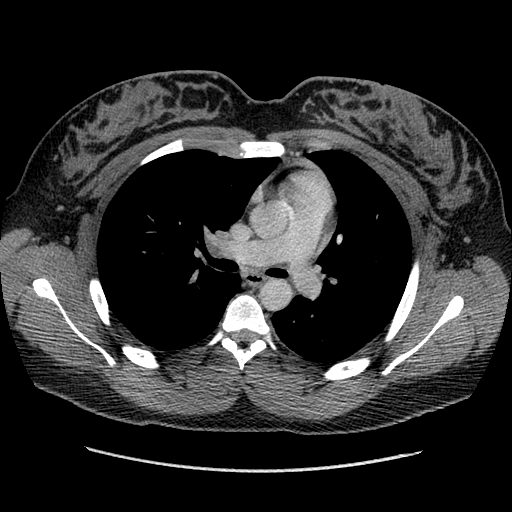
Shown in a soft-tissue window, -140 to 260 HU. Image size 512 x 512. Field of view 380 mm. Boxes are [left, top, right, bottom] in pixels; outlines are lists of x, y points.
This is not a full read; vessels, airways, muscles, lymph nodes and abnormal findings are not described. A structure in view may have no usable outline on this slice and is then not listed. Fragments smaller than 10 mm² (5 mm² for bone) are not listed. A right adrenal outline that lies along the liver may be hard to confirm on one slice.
Axial CT image, female, 14 years old, IV and oral contrast given.
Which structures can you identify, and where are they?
| Label | Position |
|---|---|
| Vertebral canal | outline 240,329 246,329 250,331 254,335 254,337 247,343 239,343 234,338 234,333 |
| Right lung | outline 187,150 205,150 234,160 254,159 255,188 239,217 226,229 212,230 202,223 204,248 199,247 197,240 193,247 193,255 217,272 224,270 213,266 208,256 230,260 235,269 231,273 239,277 238,289 227,301 217,324 204,337 183,347 163,349 139,339 112,310 98,270 98,238 108,205 139,168 168,154 with a hole 147,213 156,221 155,225 148,219 with a hole 158,228 160,230 156,234 143,233 147,229 with a hole 197,267 200,269 197,282 202,290 194,284 183,288 |
| Left lung | outline 326,150 339,150 354,156 384,182 407,222 411,258 403,292 383,327 346,357 317,361 301,355 280,338 274,326 274,315 297,296 313,302 322,293 326,281 333,286 338,282 336,277 325,273 318,262 332,239 337,246 344,239 340,231 336,232 340,215 338,196 325,171 309,157 313,152; [275, 269, 285, 277] |
| Heart | outline 296,162 312,164 327,180 334,201 333,231 324,244 303,261 265,269 245,267 238,260 233,246 236,226 261,185 283,166 |
| Esophagus | outline 249,274 261,275 265,277 265,281 258,285 247,284 244,278 |
| Right breast | outline 174,72 210,73 227,79 247,97 249,114 239,119 168,128 144,135 104,161 57,210 42,210 27,200 24,180 30,158 67,113 115,86 |
| Left breast | outline 322,78 349,79 393,88 425,100 453,119 475,139 497,177 501,192 498,212 477,223 451,221 440,214 424,186 382,149 344,131 290,125 287,101 291,94 305,82 |
| Bone | outline 40,278 45,279 50,284 60,306 76,329 93,344 99,346 104,350 113,359 114,363 110,365 104,355 97,348 80,337 71,328 59,307 53,300 47,297 42,297 36,293 33,288 33,282 34,280; outline 93,281 99,283 103,292 107,304 108,323 105,323 101,319 92,300 89,290 90,284; outline 126,346 138,348 141,350 147,350 153,356 153,359 157,365 154,368 147,368 134,363 123,352 123,349; outline 177,140 181,141 181,149 165,153 149,161 142,162 144,158 152,152; [210, 332, 221, 343]; outline 246,295 252,297 261,309 264,321 269,328 269,330 264,334 243,327 238,330 230,331 227,331 223,328 222,324 224,322 230,304 239,296; outline 226,337 235,342 236,347 244,353 250,349 251,344 256,340 262,340 265,343 265,347 246,361 241,369 234,355 222,345 222,340; outline 252,141 277,142 283,147 283,152 280,155 245,157 245,150 241,147 241,144 244,142; [268, 340, 274, 348]; outline 359,359 366,359 368,361 367,365 359,373 338,380 329,379 326,377 325,375 336,364 347,361 355,361; outline 457,295 460,296 463,300 463,306 460,312 456,316 444,322 420,347 402,361 396,364 388,373 382,373 398,356 404,354 415,347 431,331 443,314 449,302 454,296; outline 414,267 417,267 418,277 416,293 413,303 407,317 399,329 392,338 387,340 386,338 |
| Body surface (skin) | outline 171,70 219,72 258,100 283,96 304,80 317,76 371,80 429,100 471,131 489,156 501,187 505,215 510,225 511,272 510,294 493,349 479,379 464,400 384,429 314,436 287,431 192,431 159,425 127,425 88,413 36,385 18,349 1,294 1,219 6,203 33,150 67,111 112,84 |